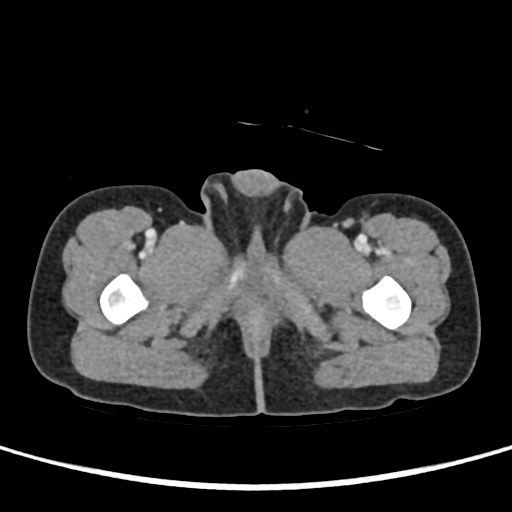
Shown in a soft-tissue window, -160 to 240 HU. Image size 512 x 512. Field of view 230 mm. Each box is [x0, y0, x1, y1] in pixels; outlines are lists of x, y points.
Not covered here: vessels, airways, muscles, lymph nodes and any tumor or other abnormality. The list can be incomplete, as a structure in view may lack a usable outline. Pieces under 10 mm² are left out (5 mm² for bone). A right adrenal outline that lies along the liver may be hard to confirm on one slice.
Transverse CT slice, boy, 2 years old, contrast given.
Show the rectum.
At [248, 308, 264, 324].
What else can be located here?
- Bones: outline 120,274 127,275 139,288 147,302 147,305 145,308 136,312 125,321 121,323 114,323 110,321 103,313 100,305 100,297 106,286; outline 385,276 389,276 395,281 410,299 410,312 407,319 395,328 386,327 369,314 363,307 362,296 364,292 376,285
- Skin surface: outline 240,170 267,172 291,185 320,210 331,210 366,194 398,193 423,199 443,211 463,237 477,287 479,349 467,378 445,394 375,410 305,417 213,418 153,413 90,401 43,375 34,363 28,345 28,302 40,249 59,213 90,191 119,185 156,186 185,200 193,200 213,176